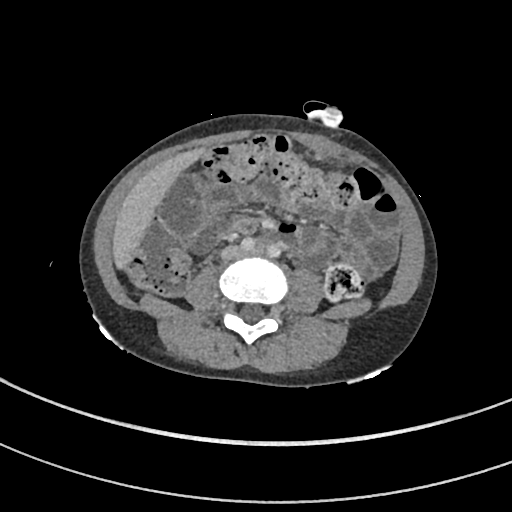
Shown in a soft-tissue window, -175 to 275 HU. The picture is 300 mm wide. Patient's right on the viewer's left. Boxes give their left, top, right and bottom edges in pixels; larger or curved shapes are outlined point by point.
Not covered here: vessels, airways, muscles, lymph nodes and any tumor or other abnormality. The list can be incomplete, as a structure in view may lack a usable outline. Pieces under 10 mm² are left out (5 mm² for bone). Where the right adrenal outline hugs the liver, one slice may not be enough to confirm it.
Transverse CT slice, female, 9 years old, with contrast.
Outlined structures:
The liver is at outline (197, 147) (203, 147) (204, 150) (191, 163) (178, 170) (169, 181) (159, 197) (137, 245) (123, 265) (118, 266) (113, 254) (113, 231) (128, 193) (134, 184) (157, 163) (172, 155). The large intestine is at outline (155, 214) (161, 223) (177, 237) (191, 258) (194, 274) (187, 290) (180, 296) (165, 296) (147, 291) (132, 284) (126, 275) (125, 266); outline (260, 131) (285, 134) (298, 154) (312, 167) (351, 175) (358, 189) (356, 203) (344, 210) (314, 200) (286, 203) (279, 185) (268, 177) (217, 185) (206, 184) (200, 179) (200, 160) (209, 148) (237, 143); left=324, top=261, right=365, bottom=302. Small intestine: outline (356, 166) (365, 166) (377, 174) (397, 200) (401, 215) (402, 235) (397, 259) (390, 269) (371, 281) (347, 259) (336, 259) (322, 271) (314, 271) (300, 264) (283, 240) (263, 241) (251, 234) (233, 231) (227, 233) (210, 253) (201, 255) (191, 251) (159, 213) (159, 204) (167, 188) (182, 171) (193, 172) (202, 185) (211, 188) (268, 180) (276, 185) (279, 198) (286, 206) (311, 203) (347, 212) (357, 206) (361, 195) (353, 172). The bones are at left=220, top=258, right=287, bottom=303; outline (226, 314) (235, 315) (240, 318) (244, 323) (250, 326) (266, 318) (275, 320) (278, 326) (275, 331) (264, 333) (257, 337) (251, 343) (248, 343) (238, 332) (226, 327) (224, 323) (224, 317). The skin surface is at outline (234, 114) (287, 115) (354, 132) (389, 159) (418, 199) (435, 241) (435, 285) (427, 311) (412, 340) (378, 374) (354, 383) (312, 387) (280, 387) (199, 377) (160, 367) (129, 353) (112, 342) (98, 326) (84, 291) (79, 265) (82, 230) (94, 202) (128, 163) (155, 143) (193, 124).